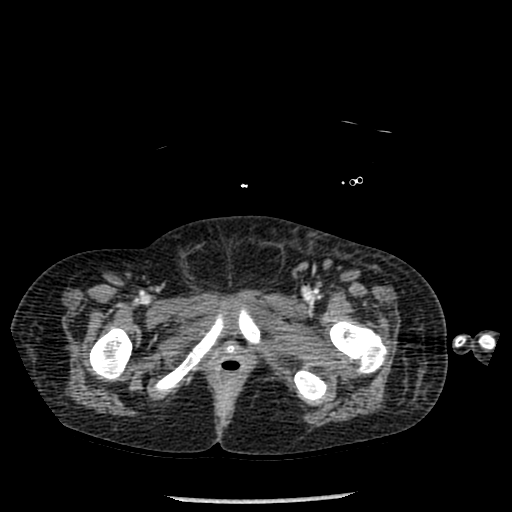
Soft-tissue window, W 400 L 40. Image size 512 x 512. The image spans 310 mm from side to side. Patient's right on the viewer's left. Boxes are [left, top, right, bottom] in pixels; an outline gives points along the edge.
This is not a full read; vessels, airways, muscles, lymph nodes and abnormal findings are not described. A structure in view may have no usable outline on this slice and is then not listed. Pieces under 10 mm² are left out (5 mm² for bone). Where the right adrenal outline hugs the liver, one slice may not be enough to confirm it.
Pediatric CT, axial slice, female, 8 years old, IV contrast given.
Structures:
Right proximal femur: [90, 328, 132, 378]
Left proximal femur: outline 338,321 348,322 355,326 365,328 380,337 385,348 385,357 383,362 375,370 369,373 360,373 357,370 362,365 362,360 344,353 332,342 329,332
Other bones: outline 218,318 221,319 222,327 208,350 199,359 197,363 173,386 166,389 159,389 156,386 159,381 177,368 187,358 212,328; [239, 310, 259, 342]; [294, 371, 325, 399]
Skin surface: outline 242,215 289,220 377,248 404,261 428,283 439,301 452,341 445,381 430,410 413,426 394,435 320,451 273,456 239,455 220,449 199,453 147,451 97,439 68,426 39,391 14,338 14,314 29,287 51,266 74,254 106,248 140,247 184,224